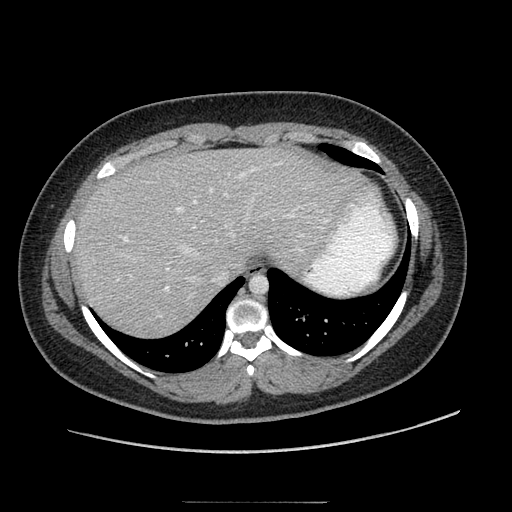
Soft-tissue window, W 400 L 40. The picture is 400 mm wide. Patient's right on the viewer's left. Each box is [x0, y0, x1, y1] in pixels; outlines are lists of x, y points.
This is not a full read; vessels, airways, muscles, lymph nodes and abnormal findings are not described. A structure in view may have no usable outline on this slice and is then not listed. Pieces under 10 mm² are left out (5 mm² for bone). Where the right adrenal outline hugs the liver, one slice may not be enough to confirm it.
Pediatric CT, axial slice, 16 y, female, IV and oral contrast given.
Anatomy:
Spinal canal: [239, 332, 257, 346]
Right lung: outline 237,278 241,278 243,282 225,308 225,326 219,346 202,365 194,369 161,371 149,367 124,352 104,330 105,326 139,340 167,338 185,328
Left lung: outline 406,253 409,258 405,278 395,302 373,332 352,349 334,355 315,355 293,347 274,329 268,308 270,269 279,270 318,296 330,300 353,300 370,296 382,288 394,275 with a hole 303,313 309,314 306,320 296,321; outline 323,144 330,144 332,146 343,148 356,156 360,156 362,158 370,160 378,166 378,169 376,170 367,167 358,167 355,165 343,163 321,149 321,146
Esophagus: [244, 262, 266, 276]
Liver: outline 262,148 287,149 357,176 325,235 300,270 290,274 269,257 254,255 193,319 165,336 136,337 106,323 92,306 74,259 78,222 94,191 116,174 159,158 198,151
Stomach: outline 365,178 376,185 389,210 397,230 397,247 375,285 352,297 330,297 305,284 300,274 324,244 352,187
Bones: [63, 220, 75, 250]; outline 83,307 85,307 90,312 103,332 119,352 137,366 141,371 138,371 122,361 102,343 86,321 82,310; [98, 163, 114, 177]; [146, 372, 153, 377]; outline 263,312 266,315 264,326 270,326 274,334 282,342 296,350 299,353 298,354 289,354 272,340 270,341 271,346 258,354 252,360 233,353 229,348 222,355 219,354 224,342 226,331 230,329 227,321 229,313 232,314 231,318 233,322 239,327 248,322 257,324 261,320 with a hole 262,328 265,334 252,348 243,348 233,339 233,335 231,333 233,331 256,331; [247, 365, 254, 375]; outline 403,293 405,294 405,301 399,315 392,326 365,353 353,360 349,360 368,344 376,330 386,319; outline 357,142 362,142 371,149 377,155 379,161 374,161 354,152 353,148; [406, 199, 418, 235]
Skin surface: outline 264,90 320,92 367,106 404,129 440,169 455,195 463,218 467,267 455,319 439,349 414,375 376,395 313,415 261,423 208,425 166,419 113,403 69,382 48,364 32,340 18,291 18,254 24,227 52,172 85,136 128,110 188,96